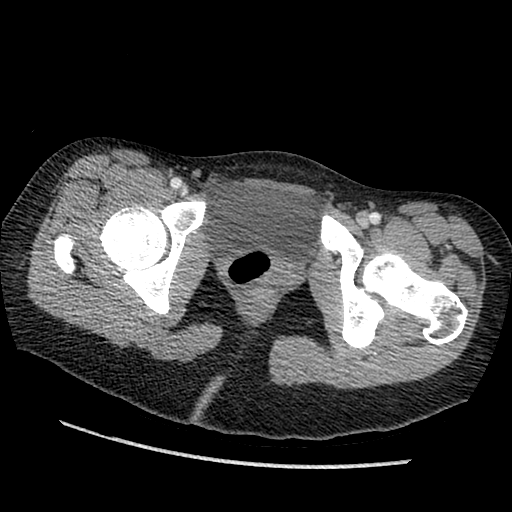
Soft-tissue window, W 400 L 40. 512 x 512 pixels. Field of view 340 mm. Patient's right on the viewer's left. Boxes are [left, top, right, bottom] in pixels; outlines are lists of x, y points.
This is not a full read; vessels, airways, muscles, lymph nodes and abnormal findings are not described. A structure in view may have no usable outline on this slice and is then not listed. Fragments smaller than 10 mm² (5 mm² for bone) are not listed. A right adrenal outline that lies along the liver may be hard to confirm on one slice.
Axial CT image, female aged 16, contrast-enhanced.
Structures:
Bladder: outline 223,181 319,198 319,224 310,255 300,262 289,261 264,244 214,255 207,239 207,223 212,198
Rectum: [238, 282, 275, 318]
Uterus with cervix: [221, 247, 301, 286]
Head of the right femur: [55, 237, 73, 272]; outline 132,206 143,208 152,213 160,221 165,238 160,257 154,263 140,269 121,267 106,253 99,239 108,220 118,211
Upper left femur: outline 387,253 395,255 422,279 441,284 458,298 467,312 461,330 453,339 442,343 429,341 423,333 423,329 430,322 427,317 393,304 363,281 367,264 375,257
Remaining bones: outline 191,201 204,202 202,221 185,237 168,288 169,309 166,313 161,314 150,308 124,281 123,276 128,270 140,270 155,263 161,263 168,257 171,249 171,234 160,211 173,203; outline 325,215 344,226 363,251 354,272 354,285 358,289 364,289 367,286 369,288 364,292 375,300 384,312 384,316 374,330 373,339 361,348 351,346 342,335 343,302 339,281 342,256 337,250 327,249 321,241 321,223
Body surface (skin): outline 93,137 120,138 183,156 216,157 251,150 288,152 309,158 373,188 454,194 482,207 510,237 510,296 491,354 471,392 460,403 393,431 362,433 327,441 275,441 225,435 162,419 99,391 22,349 14,338 1,296 1,221 47,159 72,142